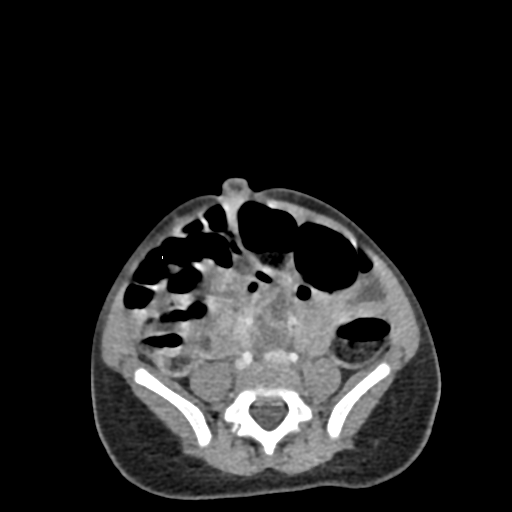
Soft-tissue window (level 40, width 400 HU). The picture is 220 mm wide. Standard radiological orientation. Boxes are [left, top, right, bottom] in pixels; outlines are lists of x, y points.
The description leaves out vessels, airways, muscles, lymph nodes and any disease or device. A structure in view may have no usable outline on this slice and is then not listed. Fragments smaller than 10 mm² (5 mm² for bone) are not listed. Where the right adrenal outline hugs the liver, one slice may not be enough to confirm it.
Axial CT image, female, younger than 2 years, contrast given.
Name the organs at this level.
Small intestine and large intestine.
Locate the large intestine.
Outline 129,280 155,289 163,298 169,316 180,327 195,355 195,365 189,373 180,377 169,375 145,356 139,348 122,309 122,293; outline 247,199 273,204 335,228 349,237 358,255 359,271 354,284 338,293 322,293 292,273 259,266 244,250 235,230 236,206; outline 359,315 374,315 384,318 391,326 391,336 385,349 367,365 359,368 345,368 338,365 331,358 328,353 328,343 335,329 344,320.
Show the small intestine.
Outline 222,199 238,199 232,213 235,238 256,266 267,272 291,275 319,294 341,294 356,284 360,277 357,246 363,246 384,280 391,317 376,313 345,317 332,329 325,345 326,353 321,357 305,358 288,349 267,349 257,353 245,351 225,360 201,359 181,325 170,315 162,293 152,285 131,279 131,273 145,252 172,228 199,208.
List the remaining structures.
Skeleton: outline 139,369 145,370 164,386 191,403 201,412 210,433 209,441 205,445 201,445 199,443 192,425 185,415 174,404 155,391 138,383 135,380 135,373; outline 247,390 256,392 255,398 248,406 248,414 262,429 268,432 274,430 285,419 289,412 289,407 287,402 277,393 266,395 264,394 265,392 277,390 295,392 309,408 311,416 306,420 299,421 296,429 290,430 283,435 275,443 273,451 268,454 262,443 256,438 249,434 238,434 241,426 239,423 228,421 225,418 226,410 242,392; outline 381,364 385,364 388,366 388,373 369,387 354,402 345,416 339,433 337,436 332,437 328,431 328,422 335,406 352,389
Outer skin contour: outline 235,180 263,190 300,192 330,206 356,226 397,267 411,287 433,339 441,387 429,438 413,463 398,475 369,487 320,487 253,497 193,501 149,493 127,480 110,460 96,428 90,393 90,350 102,305 142,243 169,212